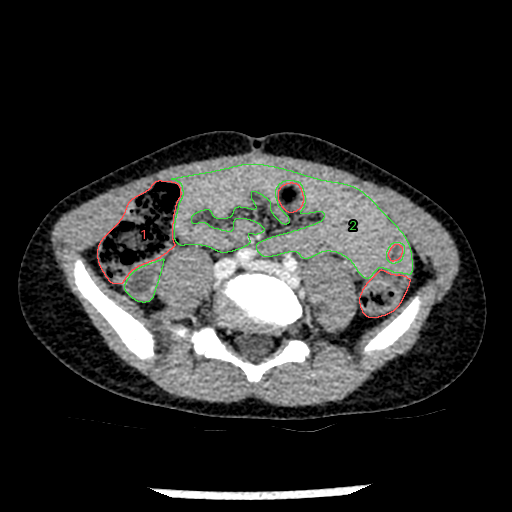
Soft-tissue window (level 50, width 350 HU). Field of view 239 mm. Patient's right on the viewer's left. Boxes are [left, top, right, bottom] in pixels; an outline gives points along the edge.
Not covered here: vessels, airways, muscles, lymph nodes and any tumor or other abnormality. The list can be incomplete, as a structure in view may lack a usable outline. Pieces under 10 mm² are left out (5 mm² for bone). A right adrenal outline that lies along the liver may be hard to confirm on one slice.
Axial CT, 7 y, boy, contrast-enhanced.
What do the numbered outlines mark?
1: large intestine
2: small intestine
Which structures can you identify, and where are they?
The large intestine is at outline 158,180 175,182 180,187 181,194 175,206 172,224 175,245 160,257 133,269 122,283 112,283 99,265 98,245 122,217 128,202; outline 290,182 298,184 301,188 303,195 303,202 301,207 293,212 286,211 281,206 278,200 278,190 282,185; outline 381,269 391,274 406,276 410,279 409,285 401,302 393,311 378,317 368,317 362,312 359,297 366,283; [388, 244, 402, 261]. Small intestine: outline 163,258 163,265 153,297 149,301 145,302 137,301 132,298 124,289 124,284 129,275 137,268; outline 241,164 274,166 359,189 405,236 411,251 411,273 379,267 365,278 349,259 329,250 308,258 295,251 261,255 256,249 258,242 314,224 324,216 321,211 300,213 305,196 300,183 293,180 283,181 275,190 277,203 288,216 288,223 281,223 271,212 270,202 252,191 255,209 239,206 227,218 216,218 205,209 191,217 193,223 205,222 227,231 233,228 235,218 259,223 264,230 257,234 249,233 247,245 220,252 200,244 178,244 174,239 174,222 183,191 181,184 171,178 with a hole 394,242 401,243 404,252 399,261 392,263 386,258 386,252. The bones are at outline 78,260 83,264 100,291 137,320 151,335 153,355 141,358 131,351 109,322 83,296 77,288 74,276 75,263; outline 206,328 213,330 225,349 233,356 245,363 255,366 265,363 279,355 292,340 304,343 309,351 303,361 291,361 274,365 267,369 258,381 250,381 244,371 232,362 206,357 202,353 199,354 196,352 192,336 195,332 199,332; outline 245,274 263,274 282,280 289,286 296,297 301,307 301,314 294,321 285,325 264,322 260,319 256,321 248,316 247,312 224,292 230,281; outline 416,298 419,300 418,309 409,327 388,346 382,349 374,349 368,352 366,351 365,348 370,341 390,324. Skin surface at outline 213,131 253,136 289,132 320,138 393,174 445,210 472,250 485,296 483,335 473,358 461,374 434,395 390,411 295,421 236,419 197,415 127,399 87,381 49,353 28,327 18,292 22,259 42,220 61,200 94,180 178,140.